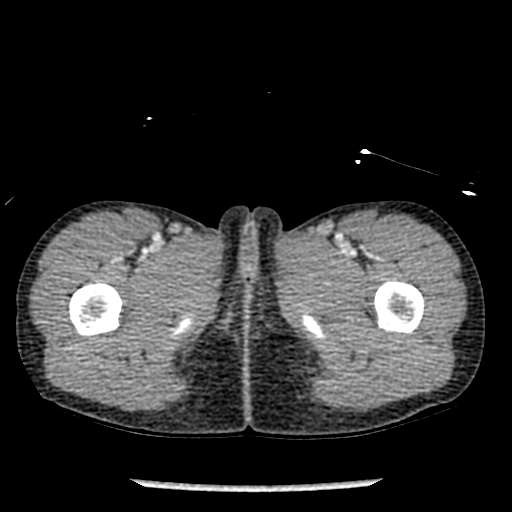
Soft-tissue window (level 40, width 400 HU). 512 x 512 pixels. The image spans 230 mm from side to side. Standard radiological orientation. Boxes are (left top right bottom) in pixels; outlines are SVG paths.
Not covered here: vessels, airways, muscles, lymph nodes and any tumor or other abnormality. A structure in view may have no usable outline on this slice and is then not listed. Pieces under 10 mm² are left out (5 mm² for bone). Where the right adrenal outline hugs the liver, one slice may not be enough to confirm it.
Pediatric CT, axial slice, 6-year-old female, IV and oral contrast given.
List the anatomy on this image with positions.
Right proximal femur: outline M93 286H107L115 292L119 299L117 322L115 327L110 331L84 332L78 327L72 314L70 307L74 296L80 290Z. The left proximal femur is at outline M387 283H402L412 287L418 293L421 303V316L414 328L410 330H399L386 326L380 321L376 296L381 287Z. Other bones: (304 316 319 333). The skin surface is at outline M106 200L162 206L206 222L243 206L265 208L287 222L297 223L352 203L400 200L422 205L438 214L455 231L477 270L485 308L484 344L477 370L465 389L450 401L388 429L345 438L288 440L256 434L172 438L117 429L72 415L40 391L26 367L16 336V293L22 268L42 234L70 210Z.